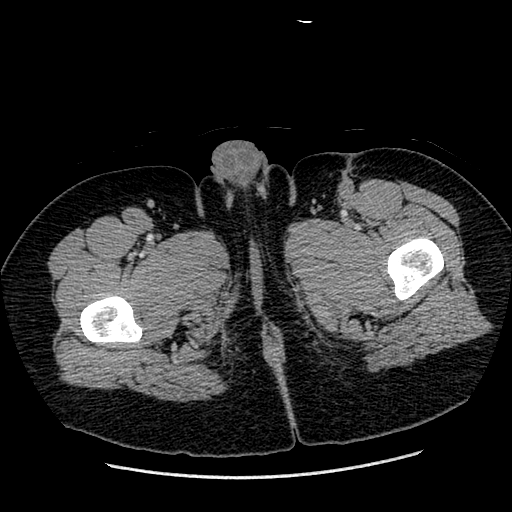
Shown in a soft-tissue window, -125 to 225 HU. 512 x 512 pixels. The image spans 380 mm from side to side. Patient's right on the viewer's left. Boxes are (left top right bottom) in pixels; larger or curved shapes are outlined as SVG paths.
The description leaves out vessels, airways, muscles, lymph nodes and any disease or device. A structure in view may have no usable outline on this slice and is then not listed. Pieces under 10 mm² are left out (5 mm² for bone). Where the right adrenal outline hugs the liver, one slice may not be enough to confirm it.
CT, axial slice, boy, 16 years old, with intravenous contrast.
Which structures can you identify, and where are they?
Right proximal femur: (80 297 141 341). The left proximal femur is at (387 239 443 299). Skin surface at outline M230 140L249 142L272 162L287 168L308 156L324 152H359L373 148L414 150L455 170L491 203L510 227V293L487 363L459 406L417 427L374 439L343 445H298L279 453L246 457H189L138 451L81 433L63 423L36 386L18 349L1 292L2 263L35 216L75 184L98 174L140 166H170L200 178L209 170L215 149Z.